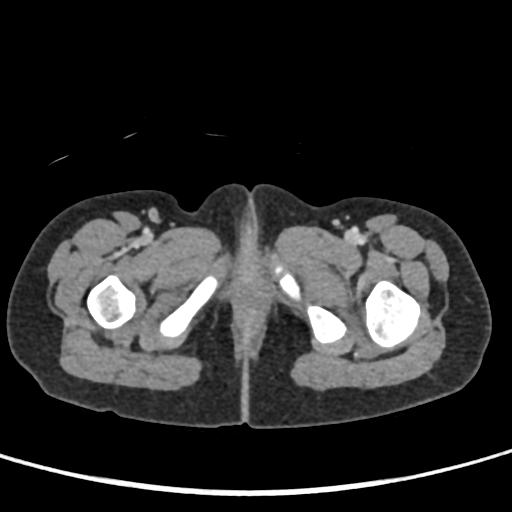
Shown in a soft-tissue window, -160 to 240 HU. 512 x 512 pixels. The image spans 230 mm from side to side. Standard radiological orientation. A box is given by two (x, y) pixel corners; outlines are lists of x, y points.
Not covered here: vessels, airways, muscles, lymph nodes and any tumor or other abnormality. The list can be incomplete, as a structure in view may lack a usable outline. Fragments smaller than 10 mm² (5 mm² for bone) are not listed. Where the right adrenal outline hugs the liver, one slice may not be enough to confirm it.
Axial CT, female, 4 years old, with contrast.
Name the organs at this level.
Upper right femur and upper left femur.
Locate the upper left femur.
Outline (379, 281) (391, 282) (412, 297) (419, 305) (419, 315) (412, 333) (400, 343) (390, 347) (384, 347) (372, 338) (366, 322) (366, 299).
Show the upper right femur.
At (87, 275)-(135, 328).
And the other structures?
Remaining bones: outline (210, 276) (215, 279) (216, 285) (209, 297) (191, 317) (184, 330) (175, 336) (164, 335) (160, 330) (162, 322) (180, 307) (191, 296) (196, 288) (206, 278); (280, 274)-(298, 297); (308, 306)-(345, 343)
Body surface (skin): outline (232, 184) (272, 185) (315, 203) (352, 197) (382, 198) (416, 206) (444, 221) (466, 248) (489, 303) (489, 341) (472, 378) (452, 395) (402, 415) (346, 427) (285, 432) (242, 427) (203, 431) (154, 427) (112, 415) (81, 411) (49, 396) (18, 362) (4, 330) (4, 314) (14, 280) (42, 229) (66, 208) (94, 196) (154, 190) (193, 204) (218, 188)